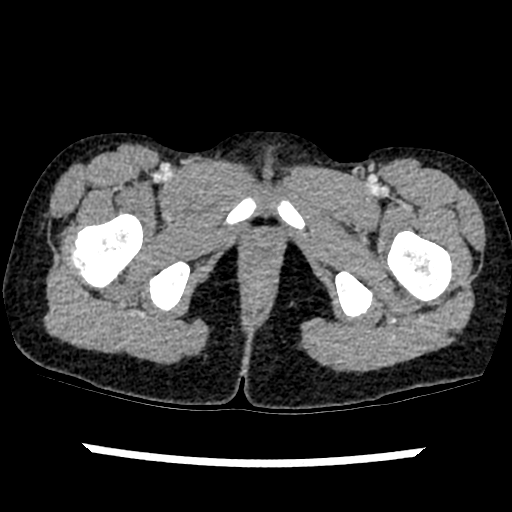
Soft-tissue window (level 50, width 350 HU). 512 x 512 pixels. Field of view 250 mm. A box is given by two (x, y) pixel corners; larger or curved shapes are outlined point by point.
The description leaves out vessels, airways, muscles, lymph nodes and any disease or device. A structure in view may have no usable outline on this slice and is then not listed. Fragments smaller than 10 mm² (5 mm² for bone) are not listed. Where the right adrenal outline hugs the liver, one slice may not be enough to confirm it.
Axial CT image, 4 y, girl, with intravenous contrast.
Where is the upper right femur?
Outline (125, 213) (139, 221) (142, 245) (114, 279) (103, 287) (95, 287) (82, 277) (72, 263) (77, 234) (87, 226) (105, 224).
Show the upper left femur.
Outline (405, 230) (440, 246) (449, 256) (451, 262) (449, 282) (440, 294) (431, 299) (422, 300) (416, 297) (400, 282) (387, 263) (386, 257) (396, 235).
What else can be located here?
Remaining bones: (149, 261)-(189, 310); outline (247, 198) (250, 198) (255, 204) (252, 213) (245, 219) (234, 223) (229, 223) (226, 220) (228, 214) (240, 202); outline (283, 201) (289, 202) (301, 216) (304, 221) (304, 225) (301, 228) (297, 228) (290, 225) (281, 217) (278, 212) (278, 206); (335, 271)-(372, 316)
Body surface (skin): outline (250, 131) (294, 134) (344, 160) (360, 158) (389, 147) (437, 150) (460, 158) (482, 175) (510, 221) (511, 271) (510, 301) (489, 358) (476, 376) (339, 407) (275, 410) (238, 399) (216, 405) (192, 406) (158, 403) (106, 391) (49, 371) (22, 352) (1, 300) (1, 273) (30, 193) (45, 168) (61, 151) (79, 140) (105, 133) (142, 134) (174, 148) (200, 150) (235, 134)